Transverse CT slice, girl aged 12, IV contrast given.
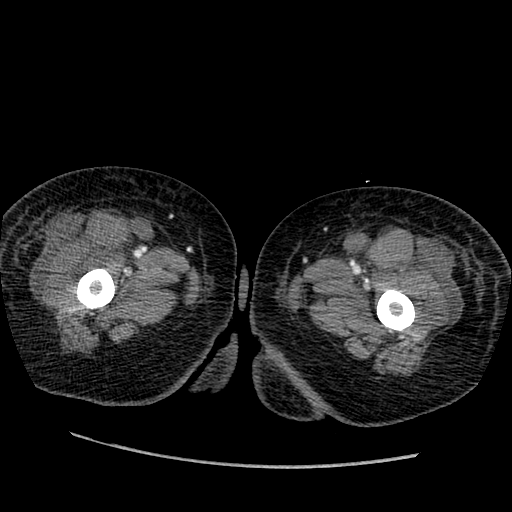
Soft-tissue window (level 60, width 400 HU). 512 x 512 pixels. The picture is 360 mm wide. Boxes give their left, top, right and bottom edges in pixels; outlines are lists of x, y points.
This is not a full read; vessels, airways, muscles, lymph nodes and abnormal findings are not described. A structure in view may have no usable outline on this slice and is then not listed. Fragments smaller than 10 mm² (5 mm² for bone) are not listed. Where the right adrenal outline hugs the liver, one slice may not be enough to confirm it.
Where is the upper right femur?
At left=77, top=268, right=114, bottom=308.
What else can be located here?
- Upper left femur: left=377, top=290, right=414, bottom=329
- Body surface (skin): outline (96, 166) (150, 170) (195, 189) (226, 221) (239, 259) (245, 266) (256, 260) (269, 235) (287, 215) (306, 202) (331, 192) (361, 186) (393, 186) (418, 190) (450, 202) (490, 234) (511, 267) (510, 295) (495, 344) (479, 379) (465, 395) (447, 407) (394, 425) (362, 427) (331, 419) (289, 419) (267, 408) (256, 393) (251, 376) (256, 340) (247, 320) (239, 314) (232, 324) (238, 349) (237, 364) (228, 382) (214, 393) (172, 396) (146, 405) (110, 406) (42, 390) (32, 379) (20, 354) (1, 295) (1, 219) (18, 199) (43, 182) (66, 172)